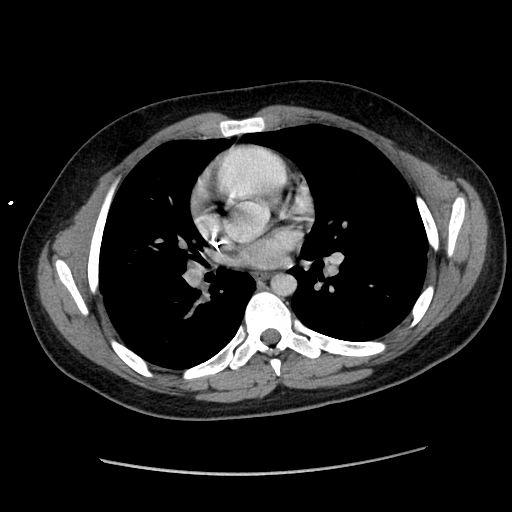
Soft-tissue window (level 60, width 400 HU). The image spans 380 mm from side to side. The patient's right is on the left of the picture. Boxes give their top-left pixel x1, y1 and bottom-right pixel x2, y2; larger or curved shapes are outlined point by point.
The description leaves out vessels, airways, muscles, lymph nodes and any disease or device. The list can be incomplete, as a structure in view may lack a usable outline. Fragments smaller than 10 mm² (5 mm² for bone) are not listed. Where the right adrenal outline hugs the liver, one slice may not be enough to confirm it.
Axial CT, male aged 16, IV contrast given.
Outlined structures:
Right lung: outline [221, 138, 228, 140, 230, 145, 203, 165, 189, 192, 189, 215, 202, 238, 202, 242, 195, 237, 190, 242, 200, 246, 197, 251, 202, 259, 185, 259, 181, 277, 199, 294, 181, 319, 188, 320, 201, 304, 211, 301, 210, 289, 214, 283, 205, 279, 210, 272, 215, 275, 220, 268, 244, 272, 253, 279, 255, 288, 245, 304, 235, 334, 215, 354, 190, 367, 165, 367, 138, 354, 123, 339, 108, 314, 100, 290, 100, 249, 104, 228, 123, 181, 153, 150, 175, 140] with a hole [169, 194, 174, 201, 173, 207, 167, 199] with a hole [176, 232, 186, 238, 192, 252, 190, 255, 177, 246] with a hole [157, 237, 165, 240, 156, 245, 158, 252, 146, 247]
Heart: outline [237, 144, 258, 145, 274, 151, 298, 173, 309, 190, 309, 229, 296, 254, 285, 264, 267, 268, 233, 265, 211, 247, 194, 223, 191, 198, 196, 183, 220, 154]
Left lung: outline [310, 124, 350, 132, 376, 148, 407, 185, 425, 231, 427, 250, 421, 288, 406, 315, 387, 332, 372, 339, 351, 341, 321, 333, 304, 324, 292, 308, 298, 280, 291, 270, 297, 266, 307, 272, 315, 261, 300, 254, 316, 221, 314, 196, 306, 176, 295, 161, 277, 149, 247, 141, 244, 136] with a hole [343, 219, 348, 221, 344, 230, 340, 225] with a hole [332, 251, 340, 251, 345, 256, 340, 272, 327, 279, 317, 292, 313, 284, 316, 277, 323, 278, 323, 263, 316, 258] with a hole [328, 283, 336, 290, 332, 294, 327, 290] with a hole [367, 283, 375, 283, 379, 291, 369, 288]
Esophagus: x1=252 y1=271 x2=269 y2=280
Vertebral canal: outline [270, 328, 276, 330, 279, 333, 279, 338, 273, 343, 265, 341, 262, 337, 262, 333]
Bone: outline [58, 260, 62, 261, 68, 267, 73, 282, 87, 310, 86, 313, 83, 313, 80, 310, 71, 293, 60, 279, 56, 268, 56, 262]; outline [112, 188, 113, 191, 105, 216, 105, 221, 101, 233, 101, 240, 99, 244, 99, 252, 97, 259, 97, 282, 92, 290, 88, 280, 88, 260, 91, 241, 98, 217, 106, 198]; outline [114, 342, 123, 346, 138, 356, 145, 364, 145, 367, 150, 375, 145, 376, 130, 367, 114, 350]; outline [262, 292, 274, 295, 284, 305, 289, 312, 291, 330, 308, 341, 310, 337, 297, 329, 295, 321, 330, 338, 347, 342, 376, 342, 383, 348, 366, 356, 342, 355, 320, 348, 319, 355, 311, 358, 289, 346, 283, 349, 277, 347, 281, 334, 275, 328, 268, 327, 259, 336, 260, 341, 267, 346, 266, 350, 257, 349, 242, 365, 234, 369, 228, 364, 214, 374, 187, 378, 185, 373, 189, 369, 215, 356, 241, 327, 243, 338, 231, 351, 233, 355, 236, 353, 248, 337, 246, 309, 252, 298]; outline [251, 118, 262, 119, 263, 127, 261, 130, 246, 131, 231, 135, 223, 134, 220, 126, 221, 122, 239, 122]; x1=270 y1=359 x2=280 y2=375; outline [428, 288, 431, 288, 432, 296, 427, 309, 421, 318, 412, 325, 412, 322, 414, 320, 414, 306, 419, 297]; outline [418, 199, 420, 199, 425, 204, 435, 224, 438, 238, 436, 248, 428, 239, 426, 228, 418, 207]; outline [458, 198, 463, 199, 464, 215, 457, 233, 453, 251, 450, 255, 448, 253, 448, 227, 450, 223, 453, 205]
Body surface (skin): outline [294, 80, 341, 82, 379, 94, 454, 144, 485, 173, 501, 210, 507, 263, 499, 297, 481, 328, 456, 353, 402, 383, 347, 401, 263, 417, 214, 421, 155, 417, 124, 407, 65, 374, 48, 357, 34, 332, 20, 287, 18, 258, 24, 233, 34, 213, 71, 157, 102, 128, 143, 106, 190, 94]